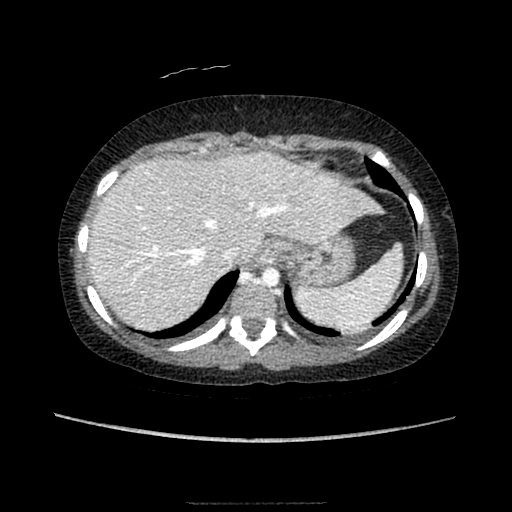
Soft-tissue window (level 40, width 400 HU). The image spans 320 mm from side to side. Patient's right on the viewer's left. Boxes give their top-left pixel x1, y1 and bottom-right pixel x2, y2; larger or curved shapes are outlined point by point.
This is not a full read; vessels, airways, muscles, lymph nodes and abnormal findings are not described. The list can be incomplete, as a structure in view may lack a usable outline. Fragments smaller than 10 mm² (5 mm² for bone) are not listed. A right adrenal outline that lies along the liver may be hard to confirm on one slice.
Axial CT image, female, 7 years old, with intravenous contrast.
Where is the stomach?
Outline [339, 232, 348, 234, 354, 244, 355, 262, 350, 275, 338, 283, 328, 285, 309, 284, 297, 277, 285, 259, 284, 248, 289, 244, 313, 247]; 10.8 cm².
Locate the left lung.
Outline [286, 292, 288, 292, 291, 298, 291, 302, 298, 314, 308, 324, 317, 328, 326, 328, 331, 330, 333, 333, 327, 335, 315, 331, 294, 319, 286, 306]; outline [366, 160, 370, 160, 383, 168, 395, 181, 401, 193, 399, 194, 385, 187, 377, 185, 368, 171, 366, 166]; 3.7 cm².
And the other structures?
Spinal canal: x1=243 y1=319 x2=263 y2=335
Right lung: outline [230, 272, 237, 273, 235, 284, 220, 308, 213, 315, 181, 335, 173, 337, 157, 337, 154, 335, 157, 332, 176, 326, 190, 318, 204, 304, 214, 285, 223, 276]; 5.3 cm²
Esophagus: x1=260 y1=242 x2=281 y2=263; 1.3 cm²
Liver: outline [254, 151, 275, 153, 352, 186, 373, 199, 383, 213, 358, 217, 312, 243, 278, 233, 266, 233, 250, 259, 221, 275, 200, 306, 169, 327, 142, 330, 118, 318, 100, 295, 89, 268, 92, 223, 109, 189, 130, 169, 151, 158, 206, 160]; 118.0 cm²
Spleen: outline [398, 242, 402, 246, 402, 268, 398, 285, 389, 302, 370, 322, 357, 328, 326, 327, 309, 320, 300, 312, 292, 294, 294, 288, 323, 289, 345, 284, 369, 269]; 18.4 cm²
Bones: x1=78 y1=226 x2=88 y2=251; outline [90, 286, 96, 291, 110, 319, 110, 322, 106, 321, 93, 306, 88, 295, 88, 287]; x1=97 y1=171 x2=117 y2=194; outline [222, 318, 225, 322, 223, 329, 210, 341, 187, 350, 175, 351, 171, 349, 172, 347, 178, 344, 181, 344, 204, 334]; outline [234, 317, 239, 317, 241, 326, 246, 333, 245, 339, 251, 342, 256, 341, 261, 337, 260, 334, 265, 327, 268, 318, 274, 322, 274, 329, 276, 332, 252, 355, 244, 345, 241, 344, 230, 334, 230, 330, 232, 328, 230, 322]; outline [403, 310, 406, 313, 405, 318, 394, 332, 385, 339, 373, 345, 359, 349, 373, 339, 399, 312]; x1=372 y1=151 x2=388 y2=165; x1=409 y1=194 x2=423 y2=222; x1=416 y1=253 x2=426 y2=285
Skin surface: outline [225, 94, 313, 96, 358, 106, 395, 127, 428, 162, 445, 192, 453, 215, 458, 247, 458, 280, 447, 324, 436, 343, 418, 360, 391, 373, 354, 381, 195, 385, 152, 377, 113, 363, 93, 352, 79, 338, 66, 311, 58, 268, 60, 223, 79, 176, 102, 146, 136, 118, 176, 102]